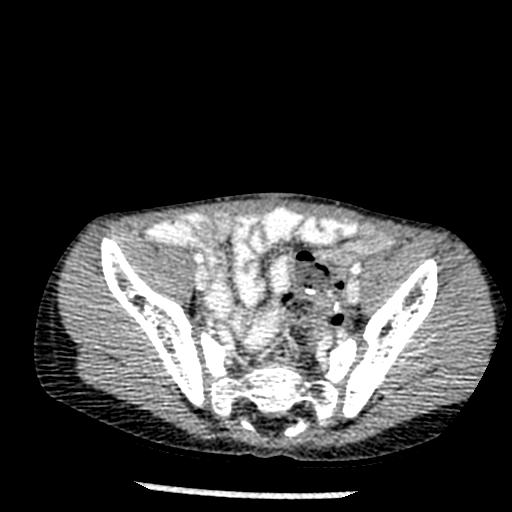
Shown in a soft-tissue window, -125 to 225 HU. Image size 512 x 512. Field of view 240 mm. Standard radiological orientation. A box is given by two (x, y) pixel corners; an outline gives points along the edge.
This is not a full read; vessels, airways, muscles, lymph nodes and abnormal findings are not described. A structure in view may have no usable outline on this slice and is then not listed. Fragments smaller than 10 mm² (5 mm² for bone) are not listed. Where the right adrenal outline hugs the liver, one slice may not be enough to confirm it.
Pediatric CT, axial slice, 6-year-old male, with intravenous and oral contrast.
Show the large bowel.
Outline (293, 243) (312, 247) (337, 268) (347, 271) (345, 300) (352, 312) (352, 318) (344, 328) (328, 335) (314, 337) (299, 329) (289, 318) (280, 299) (283, 293) (292, 287) (295, 254) (283, 246).
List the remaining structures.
- Small bowel: outline (280, 205) (314, 216) (366, 222) (394, 235) (398, 242) (388, 251) (339, 265) (311, 243) (300, 239) (280, 241) (265, 258) (263, 267) (279, 254) (291, 254) (290, 282) (279, 296) (283, 327) (263, 351) (251, 355) (237, 347) (228, 326) (216, 319) (204, 305) (209, 280) (204, 252) (193, 245) (151, 241) (144, 230) (163, 218) (190, 211) (260, 213)
- Bone: outline (104, 238) (112, 239) (117, 244) (126, 261) (147, 286) (182, 309) (191, 326) (190, 335) (201, 368) (204, 399) (199, 405) (189, 399) (167, 372) (147, 334) (112, 294) (101, 263); (201, 332)-(227, 377); outline (270, 367) (285, 367) (298, 375) (328, 382) (337, 391) (337, 401) (331, 415) (320, 419) (314, 404) (307, 399) (295, 401) (284, 410) (267, 411) (260, 409) (249, 397) (239, 395) (231, 399) (230, 410) (226, 415) (215, 413) (207, 403) (214, 382) (228, 376) (237, 377) (241, 373); (242, 418)-(253, 429); (285, 421)-(305, 436); (326, 338)-(356, 382); outline (429, 259) (437, 267) (437, 288) (428, 314) (366, 402) (355, 415) (347, 417) (343, 412) (346, 386) (351, 373) (367, 351) (368, 343) (363, 334) (368, 322) (401, 284)
- Body surface (skin): outline (251, 192) (317, 195) (434, 224) (459, 237) (485, 266) (503, 301) (497, 338) (474, 388) (451, 420) (431, 439) (396, 453) (344, 462) (303, 462) (201, 453) (160, 445) (115, 429) (60, 403) (43, 388) (33, 354) (40, 300) (59, 258) (88, 223) (113, 212)